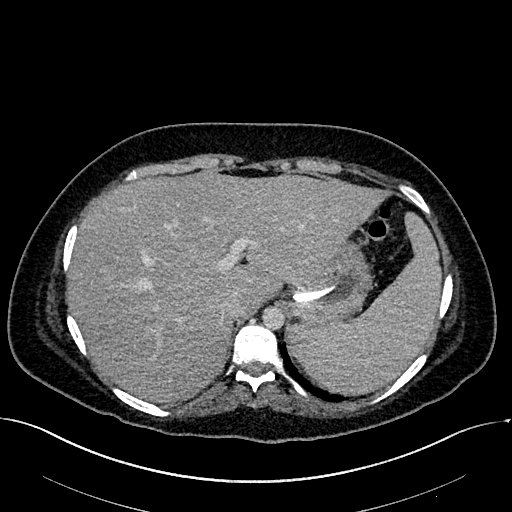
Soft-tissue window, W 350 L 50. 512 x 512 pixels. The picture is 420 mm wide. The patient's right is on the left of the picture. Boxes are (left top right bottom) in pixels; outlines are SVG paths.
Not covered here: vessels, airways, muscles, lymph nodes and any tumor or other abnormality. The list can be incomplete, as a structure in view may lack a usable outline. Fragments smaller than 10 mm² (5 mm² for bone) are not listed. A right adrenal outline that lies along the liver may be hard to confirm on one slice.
Pediatric CT, axial slice, 15-year-old male, with contrast.
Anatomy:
Vertebral canal: outline M251 362H259L263 364L266 368L265 372L258 376H253L246 373L244 371V367Z
Left lung: (283 351 295 372)
Liver: outline M198 173L242 179L297 176L385 189L391 193L348 234L328 266L314 279L301 284L284 281L276 294L242 321L240 299L235 295H225L220 308L231 321L232 328L219 372L192 395L167 402L150 401L117 385L92 359L68 304L69 268L81 217L99 199L138 180Z; area 301.2 cm²
Spleen: outline M408 211L416 214L427 226L441 266L439 302L427 345L397 378L383 387L358 395L331 391L316 382L294 359L288 342V327L292 323L310 327L339 324L362 314L414 256L405 225Z; area 84.8 cm²
Stomach: outline M347 240H351L360 249L373 279L360 312L352 319L336 323L308 325L293 322L288 308L276 299L282 284L288 282L299 286L318 278L330 266Z; area 31.7 cm²
Large bowel: outline M385 203H389L392 208V214L388 221L396 227L399 234L396 239L388 237L384 241L379 242L371 239L367 235L366 229L375 219L378 209Z; area 5.4 cm²
Bone: outline M74 226L76 228V237L73 243L69 263L67 267L64 268V245L69 231Z; outline M68 317H71L78 327L84 342L85 353H83L80 350L69 330L67 323Z; outline M115 389L125 392L139 400L152 404L163 412H166L167 414L154 415L135 408L119 398L114 391Z; outline M251 325L262 327L272 333L276 341V356L281 363L280 367L276 366L268 360L264 362L256 358H252L248 361L242 360L240 363L234 361V344L236 341V336L242 328Z; outline M238 371H241L244 374L256 378L270 371L274 375V378L272 380L263 381L258 385L256 390L254 391L249 382L245 380L236 379V374Z; (291 381 304 394); outline M421 356H425V361L422 366L396 390L376 401L378 398L387 392L407 369Z; outline M403 187L410 188L415 191L423 200L428 211H425L416 204L402 190Z; outline M448 276L451 279L452 285L451 297L445 312L442 316H440L441 298L444 283Z
Body surface (skin): outline M188 122H301L343 126L380 136L418 158L441 181L459 207L489 273L497 328L493 348L485 364L454 391L406 417L338 437L281 443L231 437L214 439L164 435L133 427L97 413L29 375L12 354L6 325L14 277L38 223L64 187L103 152L145 130Z